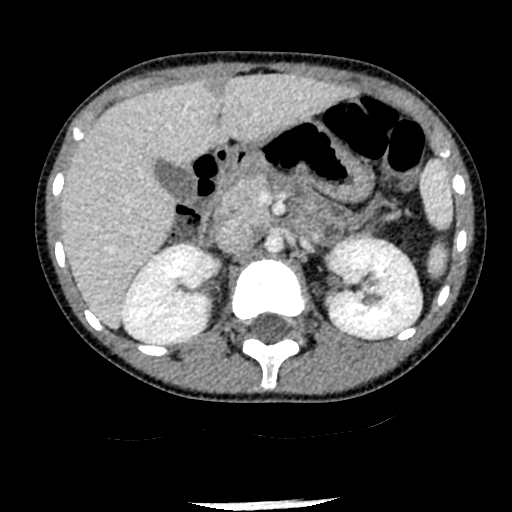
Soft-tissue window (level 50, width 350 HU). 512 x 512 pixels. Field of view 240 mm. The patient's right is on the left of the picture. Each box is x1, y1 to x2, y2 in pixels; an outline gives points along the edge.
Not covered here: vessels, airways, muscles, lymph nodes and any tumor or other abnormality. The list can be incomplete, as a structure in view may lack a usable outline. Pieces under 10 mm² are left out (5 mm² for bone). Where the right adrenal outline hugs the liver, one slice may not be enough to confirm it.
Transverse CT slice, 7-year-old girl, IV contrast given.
On this slice:
Vertebral canal: x1=251 y1=311 x2=286 y2=342
Liver: outline [264, 73, 306, 76, 351, 87, 358, 93, 333, 101, 310, 115, 255, 139, 220, 141, 185, 164, 156, 153, 151, 160, 150, 174, 174, 203, 170, 225, 162, 242, 129, 281, 121, 300, 119, 326, 109, 328, 83, 297, 74, 278, 63, 237, 64, 182, 81, 140, 99, 117, 121, 99, 202, 80, 213, 96, 220, 100, 225, 96, 230, 78]; area 60.1 cm²
Gallbladder: x1=153 y1=156 x2=195 y2=203; area 3.0 cm²
Spleen: outline [431, 158, 439, 159, 445, 169, 454, 205, 454, 219, 447, 241, 450, 250, 448, 269, 442, 280, 437, 283, 432, 282, 426, 274, 426, 259, 435, 238, 435, 229, 426, 217, 419, 189, 419, 181, 424, 166]; area 6.5 cm²
Stomach: outline [308, 119, 319, 122, 368, 169, 373, 188, 365, 201, 359, 204, 340, 201, 274, 168, 244, 173, 234, 170, 232, 160, 237, 146, 251, 144]; area 14.3 cm²
Pancreas: x1=216 y1=172 x2=270 y2=224; x1=384 y1=208 x2=402 y2=221; area 4.5 cm²
Duodenum: outline [229, 170, 239, 176, 240, 179, 222, 195, 217, 203, 214, 211, 214, 239, 212, 245, 207, 248, 198, 247, 199, 235, 206, 213, 212, 201, 218, 193]; area 1.9 cm²
Small bowel: outline [270, 170, 289, 176, 355, 211, 365, 207, 373, 194, 379, 190, 383, 196, 381, 229, 371, 236, 358, 234, 344, 237, 328, 248, 277, 224, 276, 220, 284, 216, 288, 210, 285, 201, 287, 195, 282, 191, 272, 192, 268, 174]; area 10.0 cm²
Large bowel: outline [227, 142, 232, 143, 229, 164, 203, 212, 196, 242, 194, 244, 183, 241, 166, 243, 172, 232, 176, 204, 190, 205, 196, 197, 197, 177, 190, 170, 189, 165, 204, 152]; outline [360, 94, 367, 94, 401, 110, 423, 127, 426, 146, 413, 192, 400, 194, 383, 189, 379, 185, 380, 167, 363, 161, 320, 120, 321, 114, 330, 105]; area 20.0 cm²
Right kidney: outline [175, 244, 188, 244, 206, 255, 199, 269, 180, 287, 208, 296, 212, 303, 212, 316, 201, 332, 186, 341, 175, 345, 146, 343, 126, 331, 122, 319, 124, 299, 130, 284, 145, 264, 160, 250]; area 14.7 cm²
Left kidney: outline [353, 237, 376, 238, 396, 245, 415, 269, 422, 296, 421, 310, 408, 328, 393, 336, 375, 340, 357, 337, 338, 328, 328, 315, 326, 295, 334, 286, 334, 277, 327, 257, 336, 244]; area 17.8 cm²
Bone: x1=52 y1=174 x2=63 y2=195; x1=55 y1=242 x2=64 y2=266; x1=74 y1=128 x2=83 y2=139; x1=85 y1=310 x2=101 y2=329; x1=139 y1=345 x2=165 y2=355; outline [264, 259, 281, 262, 296, 277, 303, 300, 303, 308, 298, 314, 287, 316, 264, 311, 243, 320, 233, 311, 233, 296, 240, 274, 251, 263]; outline [247, 339, 256, 339, 267, 346, 276, 344, 285, 339, 290, 339, 298, 345, 297, 352, 288, 356, 279, 365, 276, 373, 275, 385, 273, 387, 265, 388, 261, 384, 263, 371, 260, 363, 255, 358, 243, 351, 243, 343]; x1=398 y1=328 x2=415 y2=339; x1=437 y1=286 x2=449 y2=304; x1=440 y1=150 x2=449 y2=157; x1=452 y1=175 x2=464 y2=193; x1=456 y1=231 x2=466 y2=251
Body surface (skin): outline [216, 50, 317, 53, 379, 66, 421, 92, 452, 125, 473, 160, 483, 191, 486, 218, 485, 251, 473, 294, 455, 325, 426, 357, 397, 379, 374, 391, 348, 399, 316, 403, 233, 403, 175, 395, 132, 376, 93, 349, 68, 321, 48, 285, 36, 246, 36, 192, 46, 157, 67, 119, 93, 91, 135, 64, 171, 54]